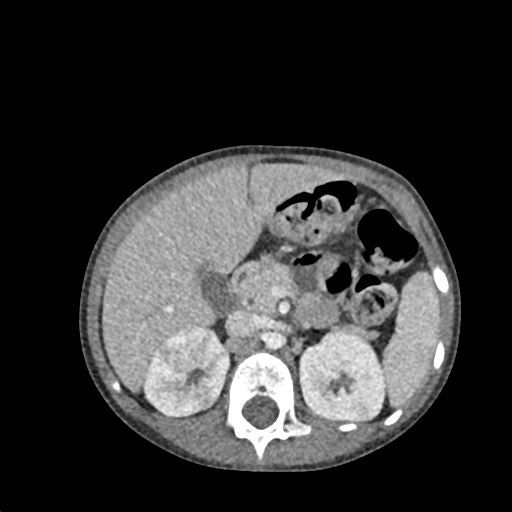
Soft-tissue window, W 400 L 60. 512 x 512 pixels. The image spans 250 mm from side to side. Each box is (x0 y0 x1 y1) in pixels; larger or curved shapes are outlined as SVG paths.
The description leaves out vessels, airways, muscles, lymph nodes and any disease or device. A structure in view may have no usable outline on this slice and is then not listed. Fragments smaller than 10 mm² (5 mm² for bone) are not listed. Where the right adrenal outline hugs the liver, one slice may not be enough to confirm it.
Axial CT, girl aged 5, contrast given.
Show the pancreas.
Outline M276 263H281L287 266L290 275V289L288 291L281 285H274L271 288V295L275 300V310L273 312L268 313L256 311L246 307L244 300L249 291V285L252 276L263 269L272 267Z; (331 324 378 339).
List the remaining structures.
Vertebral canal: outline M256 398L268 399L275 406V419L271 424L267 426H255L251 424L245 416V407L250 401Z
Liver: outline M257 164H307L333 170L343 177L301 187L277 200L268 210L255 243L230 271L220 269L209 259H200L192 265L191 274L197 292L216 319L210 325L185 328L166 338L147 364L141 390L131 391L122 383L110 362L102 331L104 292L119 246L134 225L172 192L221 170L250 168Z
Gallbladder: outline M200 261L211 263L227 278L236 298V306L230 313L224 314L216 312L208 305L200 293L193 273L194 266Z
Spleen: outline M421 271L431 276L437 290L439 321L436 342L431 362L421 383L407 400L393 407L384 375L383 352L394 332L404 285L414 273Z
Duodenum: outline M264 256L270 257L272 260V264L270 266L262 267L253 272L249 277L246 293L243 296L237 295L232 285V275L234 271L245 262L258 260Z
Small bowel: outline M313 250L337 254L345 258L353 270L351 287L340 293L336 300L339 319L322 328L297 321L294 317L295 306L291 298L292 273L289 262L293 257Z
Large bowel: outline M341 179L354 182L361 198L358 212L343 228L314 244L281 238L267 228L266 222L271 209L285 197L309 186Z; outline M376 205L389 209L415 235L419 250L410 266L385 279L396 289L398 295L391 315L380 325L366 326L356 323L350 314L354 285L366 271L358 254L355 227L363 212Z
Right kidney: outline M193 328H207L215 333L227 352V371L220 393L210 406L189 415H169L148 399L145 392L146 376L157 350L171 337Z
Left kidney: outline M330 332L358 336L371 345L377 356L383 375L384 396L378 413L369 420L324 417L311 409L304 398L299 377L300 357L308 347Z
Bone: outline M257 353H267L285 365L292 382L294 417L310 428L305 434L290 435L285 439L272 438L266 444L261 457L250 440L238 437L234 429L226 425L230 386L234 375L245 359Z with a hole M262 394H268L273 398L280 411L270 426L259 430L245 420L241 415V408L253 395Z; (340 424 355 431); (385 410 401 424); (433 268 448 292); (434 342 444 368)
Body surface (skin): outline M251 144L339 150L374 160L396 171L415 188L426 204L455 267L460 291L459 338L451 370L441 391L424 414L398 437L341 465L310 471H241L201 465L178 457L136 433L115 414L97 389L84 360L79 327L82 283L94 244L112 214L136 189L169 167L211 150Z